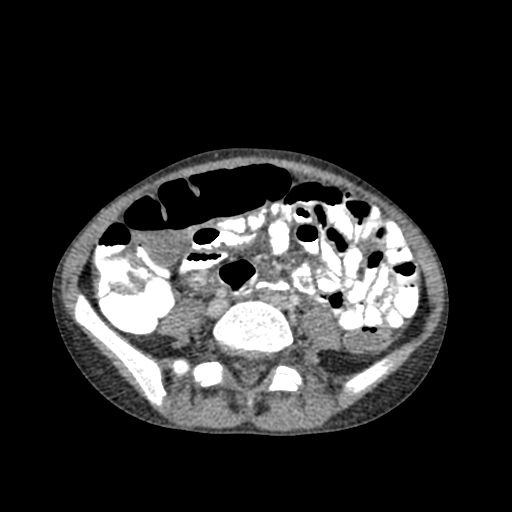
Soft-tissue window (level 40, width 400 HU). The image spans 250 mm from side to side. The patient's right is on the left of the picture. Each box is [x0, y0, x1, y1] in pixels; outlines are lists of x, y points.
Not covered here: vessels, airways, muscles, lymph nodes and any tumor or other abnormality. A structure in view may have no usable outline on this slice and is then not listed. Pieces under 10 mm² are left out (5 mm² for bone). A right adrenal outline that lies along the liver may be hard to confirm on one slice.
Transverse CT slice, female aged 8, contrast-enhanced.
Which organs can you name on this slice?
Large intestine and small intestine.
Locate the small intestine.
Outline 304,178 326,180 360,193 401,228 417,263 420,289 415,313 398,332 388,326 369,323 342,327 329,309 296,293 234,296 213,275 203,272 192,272 175,281 152,268 134,249 139,244 156,265 171,268 184,258 195,230 273,206 284,200.
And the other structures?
Large intestine: outline 260,160 278,162 293,169 295,181 288,193 279,201 259,209 194,228 185,253 169,267 155,262 148,250 136,242 132,247 133,253 157,276 169,281 175,304 147,334 131,333 115,326 100,307 97,280 90,261 106,225 129,202 151,191 161,180 205,168; [344, 325, 391, 351]
Bones: outline 80,296 84,298 93,312 110,330 158,367 161,385 165,392 159,404 153,402 146,395 124,363 100,339 76,319 75,307; [173, 360, 187, 373]; [194, 362, 222, 386]; outline 256,301 271,305 282,314 292,337 289,344 276,351 245,350 216,338 214,334 216,324 230,308 240,303; [270, 366, 301, 391]; outline 378,364 379,370 384,368 386,369 371,383 357,391 355,391 352,386 347,385 347,383 356,376
Skin surface: outline 230,148 296,152 334,164 395,203 417,224 433,246 447,285 444,335 423,380 406,399 385,414 347,429 292,436 211,434 167,428 138,419 115,406 92,386 72,359 58,329 52,302 56,269 72,240 104,207 147,178 189,157